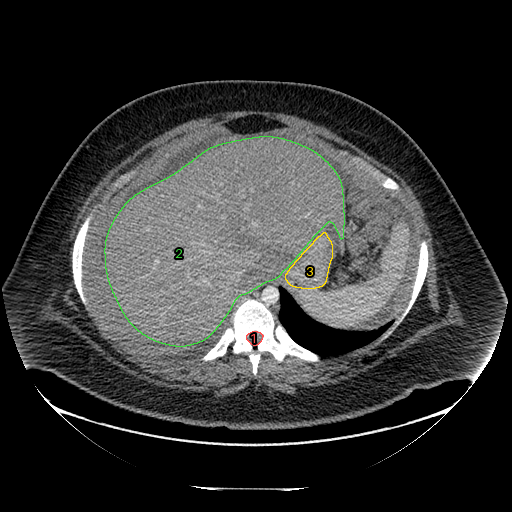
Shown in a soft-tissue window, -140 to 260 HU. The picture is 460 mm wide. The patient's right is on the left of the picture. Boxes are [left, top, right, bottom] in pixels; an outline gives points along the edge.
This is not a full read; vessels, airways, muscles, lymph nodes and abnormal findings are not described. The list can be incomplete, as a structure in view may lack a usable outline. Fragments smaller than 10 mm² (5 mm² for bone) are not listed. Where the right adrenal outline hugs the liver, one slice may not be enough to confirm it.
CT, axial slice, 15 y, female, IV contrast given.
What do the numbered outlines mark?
1: vertebral canal
2: liver
3: stomach
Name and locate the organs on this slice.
[{"structure": "liver", "location": ["outline 259,136 283,138 305,146 334,169 342,186 343,238 329,221 278,277 240,295 204,340 175,346 147,337 125,317 107,278 104,248 114,218 135,194 173,174 208,148"]},
{"structure": "vertebral canal", "location": ["[246, 331, 263, 345]"]},
{"structure": "left lung", "location": ["outline 282,290 285,290 291,296 298,307 309,318 319,324 343,332 371,332 379,329 382,329 382,331 366,344 343,353 325,354 307,349 291,337 279,318"]},
{"structure": "stomach", "location": ["[285, 232, 332, 288]"]},
{"structure": "spleen", "location": ["outline 401,218 408,227 406,263 396,288 380,309 362,322 335,327 313,317 302,307 296,296 299,291 330,293 375,278 381,272 383,253"]},
{"structure": "bone", "location": ["outline 87,220 88,227 84,239 84,246 82,249 82,275 80,281 82,294 84,298 83,301 75,283 72,258 74,244 78,233 83,224", "outline 247,300 255,300 261,303 272,315 274,329 280,326 296,344 314,354 317,359 315,361 306,360 287,353 281,360 278,360 271,352 259,350 258,344 263,335 256,330 253,330 246,337 252,347 251,351 236,353 233,347 236,342 234,339 228,344 223,355 209,360 204,359 227,329 234,330 234,315 239,306 with a hole 273,331 280,341 279,344 273,337", "[249, 354, 260, 374]", "[383, 179, 397, 189]", "outline 423,242 425,243 428,252 428,266 426,269 426,275 414,302 407,312 403,315 412,298 413,286 418,270 420,249 421,244"]},
{"structure": "body surface (skin)", "location": ["outline 208,80 301,82 338,90 374,107 414,140 452,193 506,294 506,308 494,349 481,373 471,383 447,383 415,391 397,403 345,421 296,429 249,431 192,427 138,415 96,399 49,373 31,369 25,364 11,330 2,285 61,170 86,136 121,106 169,86"]}]